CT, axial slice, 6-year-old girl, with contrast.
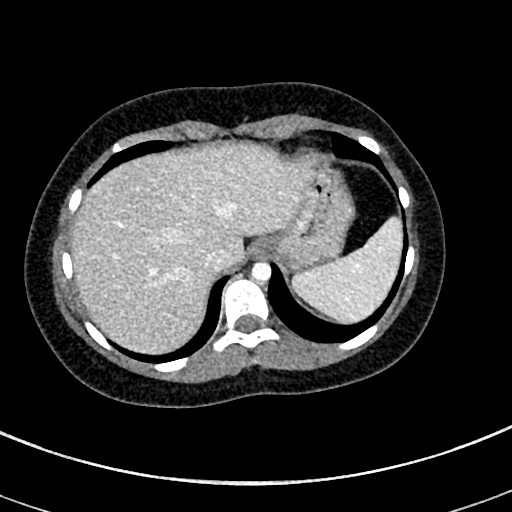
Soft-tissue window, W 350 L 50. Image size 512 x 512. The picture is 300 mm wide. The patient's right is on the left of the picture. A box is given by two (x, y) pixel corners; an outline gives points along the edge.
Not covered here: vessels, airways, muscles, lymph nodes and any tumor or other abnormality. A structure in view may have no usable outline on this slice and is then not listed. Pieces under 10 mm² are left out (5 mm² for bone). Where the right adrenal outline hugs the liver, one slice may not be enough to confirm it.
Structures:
[{"structure": "spinal canal", "location": ["(236, 314)-(259, 333)"]},
{"structure": "right lung", "location": ["outline (145, 142) (164, 142) (167, 143) (168, 146) (164, 149) (160, 149) (157, 151) (149, 151) (131, 157) (124, 161) (120, 161) (116, 165) (100, 173) (104, 165) (115, 154)", "outline (221, 280) (223, 280) (224, 282) (219, 295) (219, 312) (217, 315) (217, 322) (211, 334) (201, 346) (187, 355) (178, 357) (176, 359) (170, 359) (168, 361) (143, 360) (134, 355) (166, 356) (183, 348) (190, 342) (200, 331) (208, 313) (208, 304) (210, 301) (212, 289)"]},
{"structure": "left lung", "location": ["outline (273, 267) (279, 271) (287, 291) (298, 306) (319, 320) (337, 326) (354, 326) (367, 320) (388, 299) (395, 285) (395, 288) (382, 313) (368, 327) (343, 341) (316, 341) (297, 333) (274, 310) (268, 297)", "outline (334, 133) (340, 134) (372, 152) (381, 163) (382, 170) (370, 161) (358, 159) (355, 157) (342, 157) (337, 155) (334, 152) (334, 145) (332, 143) (332, 135)"]},
{"structure": "esophagus", "location": ["(248, 238)-(270, 254)"]},
{"structure": "liver", "location": ["outline (232, 143) (257, 146) (285, 162) (311, 168) (312, 176) (301, 205) (282, 228) (243, 238) (241, 258) (210, 280) (197, 327) (181, 346) (165, 353) (149, 354) (116, 343) (90, 316) (76, 280) (71, 237) (84, 196) (100, 178) (131, 160)"]},
{"structure": "spleen", "location": ["outline (393, 215) (401, 225) (399, 263) (387, 293) (371, 313) (356, 322) (343, 323) (322, 313) (295, 292) (292, 286) (294, 275) (361, 248)"]},
{"structure": "stomach", "location": ["outline (325, 167) (334, 168) (342, 174) (353, 202) (354, 218) (345, 235) (342, 249) (335, 257) (292, 272) (272, 252) (270, 235) (283, 230) (292, 222) (308, 195) (316, 171)"]},
{"structure": "bones", "location": ["(62, 253)-(72, 277)", "(69, 190)-(81, 210)", "(86, 323)-(109, 348)", "(113, 144)-(121, 151)", "(155, 358)-(186, 372)", "outline (241, 280) (248, 281) (258, 287) (265, 300) (267, 316) (264, 319) (249, 312) (244, 313) (235, 320) (231, 329) (250, 334) (257, 330) (268, 328) (278, 337) (276, 339) (262, 340) (252, 347) (233, 342) (219, 351) (214, 348) (214, 344) (230, 329) (227, 325) (225, 293) (230, 285)", "outline (373, 326) (376, 327) (374, 334) (362, 344) (349, 349) (344, 349) (340, 347) (342, 344) (351, 340)", "(359, 137)-(379, 152)", "(399, 187)-(408, 207)", "(405, 247)-(414, 273)"]},
{"structure": "skin surface", "location": ["outline (265, 82) (318, 84) (354, 97) (392, 128) (425, 172) (441, 211) (445, 265) (439, 295) (424, 330) (412, 347) (388, 368) (360, 381) (323, 391) (254, 395) (189, 408) (135, 405) (98, 393) (78, 380) (54, 354) (36, 324) (26, 296) (26, 241) (36, 206) (48, 181) (76, 140) (99, 117) (124, 102) (171, 88) (242, 86)"]}]